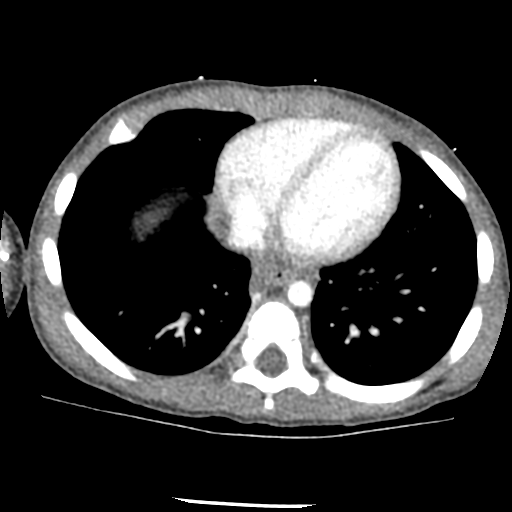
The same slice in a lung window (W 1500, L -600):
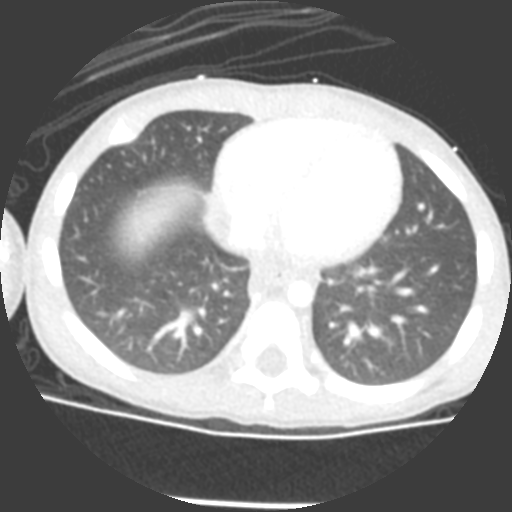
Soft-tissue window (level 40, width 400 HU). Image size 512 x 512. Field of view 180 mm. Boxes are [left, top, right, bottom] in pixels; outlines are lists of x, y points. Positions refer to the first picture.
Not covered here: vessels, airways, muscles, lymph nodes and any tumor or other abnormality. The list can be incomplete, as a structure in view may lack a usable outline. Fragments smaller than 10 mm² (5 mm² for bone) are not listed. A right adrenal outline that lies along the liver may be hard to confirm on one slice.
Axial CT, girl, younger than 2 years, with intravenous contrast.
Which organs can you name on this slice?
Spinal canal, right lung, left lung, heart, esophagus, left nipple region and liver.
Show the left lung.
Outline 397,145 405,147 421,160 463,205 475,237 477,282 467,314 451,344 434,363 408,379 370,385 347,379 328,364 312,335 312,303 322,281 321,271 347,264 364,253 382,235 397,212 402,199 with a hole 350,321 362,330 362,337 346,346 343,338.
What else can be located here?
- Spinal canal: [260, 348, 282, 369]
- Right lung: outline 185,108 235,111 253,119 250,125 224,144 217,158 210,191 204,198 207,228 223,246 249,261 250,306 239,330 211,362 192,372 161,375 121,360 79,319 64,289 57,240 76,184 92,160 107,147 132,140 154,116 with a hole 157,208 164,208 166,212 143,231 137,222
- Heart: outline 284,117 322,117 360,124 378,132 395,154 400,182 395,208 375,237 346,259 316,267 299,267 277,259 242,253 228,245 220,234 214,210 214,186 224,148 240,132 261,122
- Esophagus: [264, 261, 299, 288]
- Left nipple region: [404, 122, 423, 135]
- Liver: outline 181,189 185,192 185,197 149,235 140,241 137,240 131,230 131,221 135,213 157,196
- Bones: [41, 238, 60, 285]; [54, 173, 76, 214]; outline 66,312 73,315 122,363 134,377 134,379 125,378 114,373 88,353 68,328 64,319 64,314; [109, 120, 134, 143]; outline 271,302 283,304 292,311 299,329 298,339 303,367 318,381 318,386 310,394 293,386 273,392 269,396 273,406 268,409 264,406 268,397 266,392 250,383 234,381 232,377 247,364 241,349 248,337 247,322 262,306 with a hole 271,342 280,347 288,362 288,368 274,378 265,376 253,365 255,357; outline 330,374 342,378 348,382 369,388 388,388 417,380 421,380 422,382 412,394 401,400 385,403 367,403 350,399 327,388 326,381; outline 421,151 429,152 440,159 455,174 463,186 465,192 464,199 460,198 446,185 424,159; outline 475,307 479,307 482,314 481,324 477,335 466,352 457,360 451,362 451,348 466,318 471,310; [477, 232, 494, 283]
- Skin surface: outline 196,79 272,85 309,84 348,90 409,116 449,148 481,192 510,246 507,252 510,272 507,303 510,303 510,309 481,373 467,390 414,415 349,427 286,429 178,417 135,405 74,377 50,356 26,316 1,301 1,223 18,223 34,212 63,161 108,111 139,94